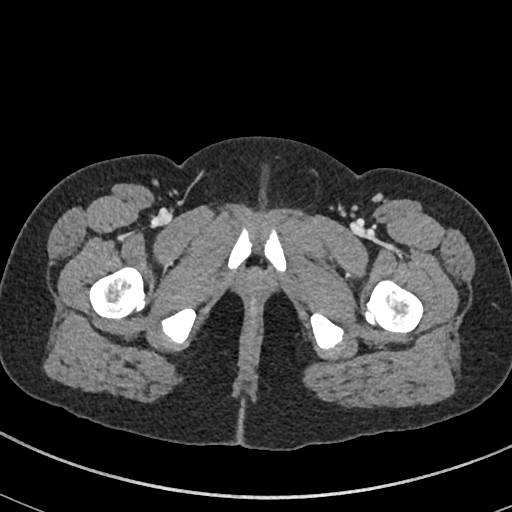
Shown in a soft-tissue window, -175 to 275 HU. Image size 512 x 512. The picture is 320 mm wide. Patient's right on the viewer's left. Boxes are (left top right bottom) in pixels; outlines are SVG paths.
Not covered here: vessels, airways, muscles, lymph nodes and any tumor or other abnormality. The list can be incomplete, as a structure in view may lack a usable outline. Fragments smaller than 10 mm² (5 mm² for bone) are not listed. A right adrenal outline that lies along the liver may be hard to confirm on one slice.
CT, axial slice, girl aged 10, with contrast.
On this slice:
[{"structure": "rectum", "location": ["(247 295 260 315)"]},
{"structure": "upper right femur", "location": ["(89 267 144 317)"]},
{"structure": "upper left femur", "location": ["(366 280 422 332)"]},
{"structure": "remaining bones", "location": ["(162 308 195 343)", "outline M244 229L247 231L248 239L251 244L250 252L235 268H230L228 266L230 254Z", "outline M273 230L281 246L286 264L285 269L283 271L277 269L264 252L265 244Z", "(310 313 343 349)"]},
{"structure": "body surface (skin)", "location": ["outline M246 136H270L302 142L358 172L379 168L413 172L451 188L467 200L487 222L510 263V377L478 406L451 419L412 431L383 433L289 451L182 445L148 439L89 423L25 394L1 370L0 279L1 269L14 242L38 203L63 179L96 162L136 154L183 160L211 144Z"]}]